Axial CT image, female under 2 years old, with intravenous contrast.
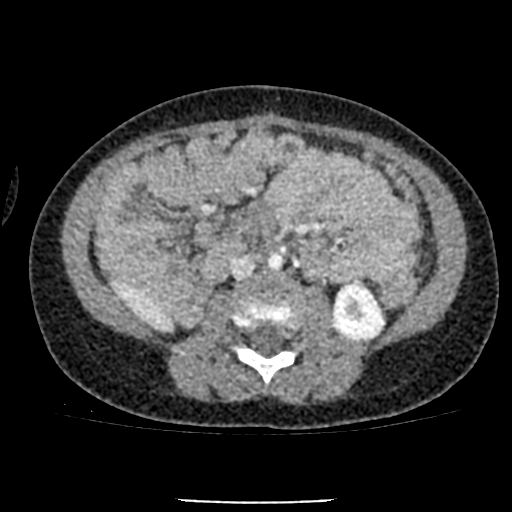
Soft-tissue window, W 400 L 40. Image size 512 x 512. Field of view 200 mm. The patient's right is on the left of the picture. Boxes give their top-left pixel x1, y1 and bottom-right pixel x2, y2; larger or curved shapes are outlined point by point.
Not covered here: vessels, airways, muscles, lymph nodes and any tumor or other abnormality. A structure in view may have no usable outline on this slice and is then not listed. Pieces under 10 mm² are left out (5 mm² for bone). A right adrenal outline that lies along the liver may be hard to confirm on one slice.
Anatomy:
[{"structure": "spinal canal", "location": ["x1=251 y1=326 x2=284 y2=357"]},
{"structure": "liver", "location": ["outline [114, 279, 119, 279, 132, 285, 158, 305, 171, 320, 173, 324, 173, 332, 171, 334, 159, 333, 144, 323, 112, 289, 110, 283]"]},
{"structure": "small intestine", "location": ["outline [227, 131, 238, 133, 230, 143, 231, 149, 259, 163, 263, 163, 273, 150, 277, 133, 288, 132, 301, 136, 311, 146, 352, 155, 376, 167, 387, 178, 392, 193, 411, 202, 422, 217, 421, 258, 416, 268, 398, 269, 381, 285, 367, 278, 329, 284, 305, 279, 296, 249, 287, 242, 262, 256, 238, 254, 229, 261, 226, 278, 213, 289, 199, 321, 190, 330, 180, 327, 138, 286, 120, 277, 107, 277, 95, 254, 93, 220, 100, 192, 109, 175, 122, 164, 164, 144]"]},
{"structure": "large intestine", "location": ["x1=232 y1=126 x2=275 y2=161", "outline [365, 151, 371, 151, 379, 154, 397, 166, 415, 186, 419, 193, 420, 201, 415, 203, 401, 194, 394, 187, 389, 176, 379, 166, 373, 162, 364, 161, 361, 157, 361, 154]", "x1=378 y1=271 x2=418 y2=309"]},
{"structure": "left kidney", "location": ["x1=332 y1=284 x2=384 y2=341"]},
{"structure": "bones", "location": ["x1=238 y1=319 x2=245 y2=323", "outline [241, 348, 252, 350, 264, 358, 271, 358, 282, 352, 290, 352, 293, 355, 293, 360, 290, 364, 278, 369, 268, 380, 266, 380, 254, 367, 244, 362, 239, 357, 238, 350]", "x1=253 y1=308 x2=288 y2=319"]},
{"structure": "skin surface", "location": ["outline [235, 85, 307, 89, 374, 108, 432, 145, 455, 166, 476, 193, 487, 215, 496, 252, 496, 314, 489, 337, 475, 363, 436, 399, 392, 419, 304, 433, 185, 426, 137, 417, 100, 401, 70, 379, 52, 357, 32, 302, 29, 253, 38, 214, 55, 185, 88, 148, 132, 116, 185, 94]"]}]